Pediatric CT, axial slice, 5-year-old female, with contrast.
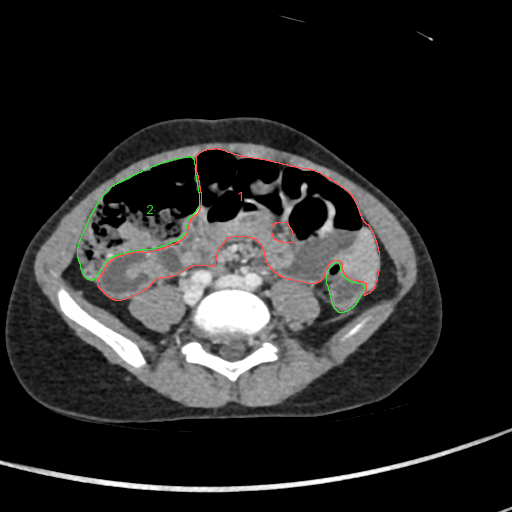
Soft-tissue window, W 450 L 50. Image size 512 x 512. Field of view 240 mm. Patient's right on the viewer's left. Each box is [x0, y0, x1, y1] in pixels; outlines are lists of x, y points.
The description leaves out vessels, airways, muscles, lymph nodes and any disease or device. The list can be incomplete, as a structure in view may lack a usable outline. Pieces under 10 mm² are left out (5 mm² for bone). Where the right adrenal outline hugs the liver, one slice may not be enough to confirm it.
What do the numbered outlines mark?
1: small intestine
2: large intestine
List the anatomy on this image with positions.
Small intestine at outline 214,148 312,169 347,190 377,243 379,270 374,288 364,295 366,284 347,277 338,260 328,265 323,278 316,283 282,277 267,264 264,251 255,239 232,236 219,248 212,266 194,265 175,275 158,278 143,291 125,299 114,300 107,296 97,281 110,260 132,252 157,250 185,236 190,219 201,206 196,155 with a hole 277,222 288,224 293,235 291,242 273,237 271,227. Large intestine: outline 188,156 194,159 199,206 188,219 184,234 160,247 115,255 105,262 94,279 87,279 80,268 77,247 102,195 114,184 142,170; outline 335,262 339,263 341,273 347,279 364,285 363,292 356,304 352,308 344,312 338,312 333,307 328,287 326,284 327,271 329,267. The bones are at outline 61,289 63,289 89,316 134,343 139,350 144,363 138,367 129,364 99,336 67,316 60,307 59,303 58,293; outline 192,342 198,343 206,353 228,362 243,360 262,347 266,342 270,343 276,348 274,353 277,357 274,360 263,361 253,365 239,374 234,380 231,380 225,375 206,365 189,362 186,359 186,355 182,352 182,348; outline 226,289 234,289 256,296 267,309 269,314 267,322 253,333 246,333 240,330 230,331 227,329 211,332 199,325 195,320 195,316 201,302 210,294. Skin surface: outline 232,117 268,119 307,135 378,188 407,216 429,253 441,296 439,337 428,359 387,397 363,407 315,417 194,419 108,425 74,419 47,409 20,383 2,340 2,323 14,281 33,237 96,165 132,134 167,120.